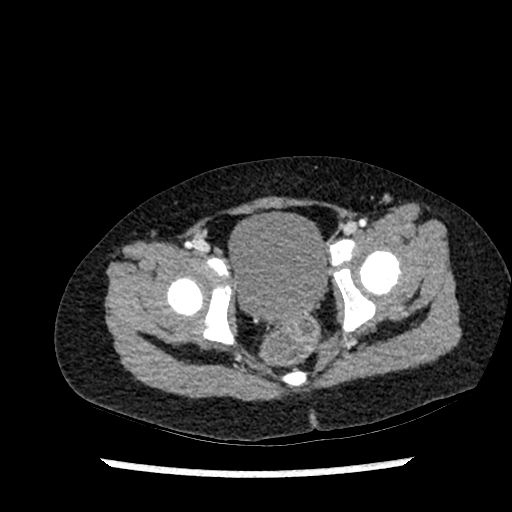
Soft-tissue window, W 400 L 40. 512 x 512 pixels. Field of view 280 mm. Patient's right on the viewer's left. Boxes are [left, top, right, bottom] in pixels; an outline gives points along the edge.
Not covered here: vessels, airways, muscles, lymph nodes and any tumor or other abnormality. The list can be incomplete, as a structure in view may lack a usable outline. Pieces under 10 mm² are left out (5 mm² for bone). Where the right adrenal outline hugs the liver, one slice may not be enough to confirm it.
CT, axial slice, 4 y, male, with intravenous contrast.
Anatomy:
| Label | Position |
|---|---|
| Right femoral head | outline 182,277 190,278 197,285 202,295 202,304 200,308 197,312 191,315 184,315 176,311 170,305 167,298 167,293 170,287 |
| Urinary bladder | outline 270,212 298,214 311,221 320,234 327,266 326,288 319,303 301,315 280,322 264,321 242,309 229,253 230,236 237,223 247,216 |
| Rectum | outline 305,315 313,317 321,328 321,337 312,353 297,365 289,367 267,365 261,359 258,348 270,329 |
| Left femoral head | outline 378,251 388,251 392,253 399,260 402,268 401,275 396,284 383,293 375,293 369,290 364,286 361,280 361,269 365,260 369,255 |
| Other bones | outline 226,286 228,286 230,289 226,318 229,330 233,338 233,341 231,343 224,343 221,341 208,339 203,335 203,332 207,327 205,319 212,298 212,293 216,288 224,288; [207, 258, 227, 275]; [284, 372, 305, 385]; outline 341,240 351,240 354,243 351,251 351,257 348,260 344,260 341,263 334,265 332,263 330,246; outline 344,268 347,268 350,271 350,277 354,286 366,299 375,306 374,314 369,319 350,331 346,331 343,327 345,314 344,299 334,277 335,272 338,272 |
| Outer skin contour | outline 286,156 346,158 389,170 454,203 480,225 510,269 510,298 493,349 476,382 457,395 370,425 260,441 224,441 173,433 105,411 79,396 60,369 54,332 62,295 83,258 124,216 163,190 215,168 |